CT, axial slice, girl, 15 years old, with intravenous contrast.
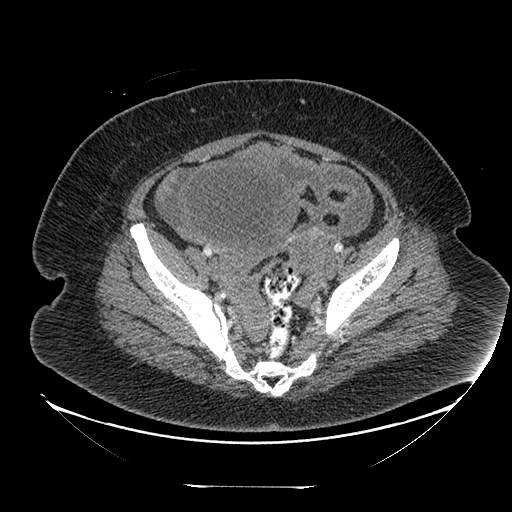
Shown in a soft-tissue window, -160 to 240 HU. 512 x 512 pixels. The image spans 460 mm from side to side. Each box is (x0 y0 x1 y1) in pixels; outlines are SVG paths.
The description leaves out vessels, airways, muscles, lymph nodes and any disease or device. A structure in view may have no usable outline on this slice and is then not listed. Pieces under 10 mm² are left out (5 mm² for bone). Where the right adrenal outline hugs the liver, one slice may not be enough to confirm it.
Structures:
| Label | Position |
|---|---|
| Large intestine | (263 260 302 331); 15.1 cm² |
| Urinary bladder | outline M232 159L280 173L290 189V218L271 248L263 253L238 254L214 247L187 232L179 217L177 194L185 178L209 162Z; 70.6 cm² |
| Rectum | (270 329 290 357); 3.6 cm² |
| Bones | outline M136 224L143 225L156 256L172 275L184 285L203 293L212 302V311L219 322L214 304L220 308L226 320L228 343L244 372H251L258 362L269 367L281 364L291 369L297 368L313 354L315 366L312 372L294 379L290 387L280 395L262 392L251 381L237 379L229 374L226 371V361L219 358L201 340L182 310L151 279L130 231Z with a hole M264 374L284 376L271 388L261 378Z; outline M394 238L398 240V254L394 265L384 281L332 333H328L325 325L326 310L333 292L344 281L368 264Z |
| Skin surface | outline M259 78L316 80L366 96L417 128L449 165L467 196L471 210L470 220L460 231V238L489 262L509 287L494 349L471 384L431 395L345 429L293 437L298 434L222 433L225 437L168 427L117 409L63 379L35 356L29 338L31 323L38 310L50 302L61 288L57 281L47 279L38 271L33 260V238L48 195L80 143L114 115L150 98L208 82Z; (228 436 290 437) |